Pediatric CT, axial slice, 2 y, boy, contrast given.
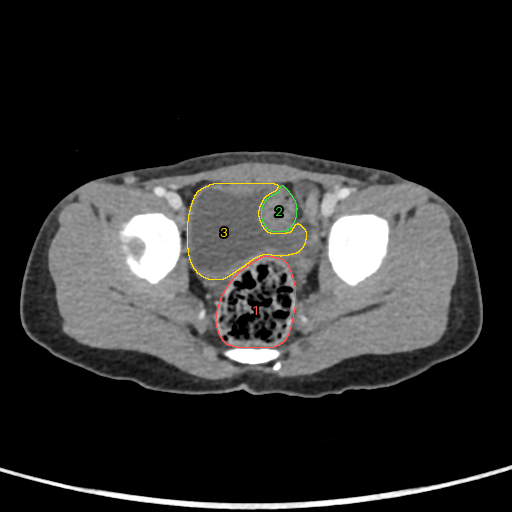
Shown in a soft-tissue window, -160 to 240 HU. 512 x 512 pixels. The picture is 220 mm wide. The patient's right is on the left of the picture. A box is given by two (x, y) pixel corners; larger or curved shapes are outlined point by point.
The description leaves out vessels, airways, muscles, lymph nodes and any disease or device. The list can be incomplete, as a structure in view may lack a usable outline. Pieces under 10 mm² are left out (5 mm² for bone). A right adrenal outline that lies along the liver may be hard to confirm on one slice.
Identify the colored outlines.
1: rectum
2: large intestine
3: urinary bladder
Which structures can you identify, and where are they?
Large intestine: (261, 185)-(297, 231); about 2.3 cm² on this slice
Urinary bladder: outline (213, 183) (277, 184) (277, 189) (267, 195) (259, 207) (261, 224) (271, 233) (289, 232) (295, 224) (300, 224) (306, 231) (303, 247) (288, 255) (260, 255) (223, 279) (201, 276) (189, 259) (187, 221) (196, 192); about 14.0 cm² on this slice
Rectum: outline (262, 256) (283, 259) (291, 271) (295, 285) (295, 307) (289, 333) (282, 343) (273, 347) (228, 345) (216, 327) (220, 298) (233, 277); about 10.9 cm² on this slice
Skeleton: outline (152, 213) (162, 214) (171, 220) (177, 228) (179, 237) (179, 254) (174, 266) (155, 283) (151, 283) (137, 275) (127, 262) (129, 256) (138, 262) (140, 260) (146, 248) (145, 243) (137, 236) (128, 237) (122, 234) (126, 225) (135, 216); (227, 349)-(278, 363); outline (367, 214) (374, 215) (386, 222) (388, 229) (386, 250) (378, 267) (368, 276) (351, 285) (342, 279) (333, 268) (329, 258) (330, 233) (333, 225) (340, 218)
Outer skin contour: outline (230, 151) (290, 152) (376, 168) (411, 180) (442, 198) (465, 226) (477, 267) (482, 320) (473, 342) (458, 355) (399, 383) (319, 397) (300, 397) (243, 392) (186, 394) (159, 391) (74, 365) (46, 350) (29, 335) (20, 312) (24, 271) (42, 224) (63, 198) (101, 177)